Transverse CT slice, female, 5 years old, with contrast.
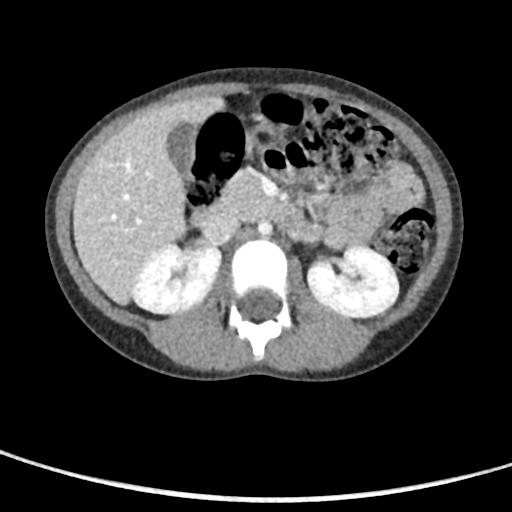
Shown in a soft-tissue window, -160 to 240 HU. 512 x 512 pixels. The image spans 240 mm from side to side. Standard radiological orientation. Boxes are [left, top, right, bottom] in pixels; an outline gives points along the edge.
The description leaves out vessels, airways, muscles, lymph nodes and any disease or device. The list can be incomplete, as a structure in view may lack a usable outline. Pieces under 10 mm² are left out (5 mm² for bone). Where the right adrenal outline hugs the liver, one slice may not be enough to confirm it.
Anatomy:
[{"structure": "liver", "location": ["outline 204,95 218,96 222,104 201,120 184,117 174,121 163,139 165,157 184,187 181,211 185,232 179,239 160,245 143,258 135,270 130,299 123,304 117,303 91,277 77,248 73,205 80,175 96,150 130,120 158,106"], "area": "33.8 cm²"},
{"structure": "right kidney", "location": ["outline 170,244 183,251 215,246 221,254 221,262 211,287 200,304 180,312 154,313 136,302 136,277 150,256"], "area": "10.2 cm²"},
{"structure": "gallbladder", "location": ["outline 184,120 193,122 195,124 193,156 189,167 189,174 187,176 182,176 176,171 169,160 165,150 166,136 168,132 173,126"], "area": "2.8 cm²"},
{"structure": "large intestine", "location": ["outline 225,108 236,112 245,123 249,139 247,160 218,198 196,208 186,218 184,204 195,160 197,130 212,113", "outline 270,91 308,94 359,108 389,128 397,139 397,150 371,173 353,177 332,175 295,137 259,115 254,101", "outline 413,206 428,208 434,212 437,221 433,244 422,269 414,276 407,276 399,272 381,251 370,245 370,242 392,217"], "area": "32.8 cm²"},
{"structure": "duodenum", "location": ["outline 219,200 223,201 232,214 231,217 197,226 194,223 194,214 198,210"], "area": "1.4 cm²"},
{"structure": "pancreas", "location": ["outline 243,172 248,172 256,176 260,180 262,192 274,199 280,205 282,216 279,220 275,221 268,218 256,221 244,220 241,219 229,206 225,198 226,190 231,182"], "area": "4.1 cm²"},
{"structure": "spinal canal", "location": ["outline 257,289 264,289 271,292 278,300 278,307 276,311 268,317 262,319 250,319 243,316 240,313 237,304 245,294"]},
{"structure": "stomach", "location": ["outline 259,125 268,125 272,127 283,136 284,140 279,145 271,145 262,148 256,147 252,141 252,131"], "area": "1.3 cm²"},
{"structure": "small intestine", "location": ["outline 290,139 322,171 341,180 363,178 395,160 402,160 421,179 426,200 388,216 373,231 367,243 356,242 341,247 330,247 320,242 296,243 280,225 296,192 291,186 270,177 258,158 262,150 279,148"], "area": "21.5 cm²"},
{"structure": "left kidney", "location": ["outline 350,246 363,246 381,255 397,279 396,300 388,308 374,315 361,317 342,315 325,307 310,291 308,269 319,261 326,261 339,278 348,281 356,281 359,278 359,273 347,262 343,254"], "area": "9.7 cm²"},
{"structure": "bones", "location": ["outline 256,240 266,240 276,245 284,255 286,260 284,301 290,322 288,326 281,327 278,335 265,343 260,358 254,354 250,341 246,337 241,338 238,329 230,323 232,306 235,307 242,321 256,325 268,320 277,322 277,316 284,306 282,297 269,287 252,286 241,294 234,287 232,270 234,256 243,245"]},
{"structure": "skin surface", "location": ["outline 241,66 312,70 366,88 389,100 418,122 439,146 454,172 461,195 463,238 449,290 424,330 397,356 371,371 346,379 320,382 257,375 205,381 159,373 126,358 97,337 75,313 56,279 46,243 45,206 54,175 75,143 111,110 148,90 197,72"]}]